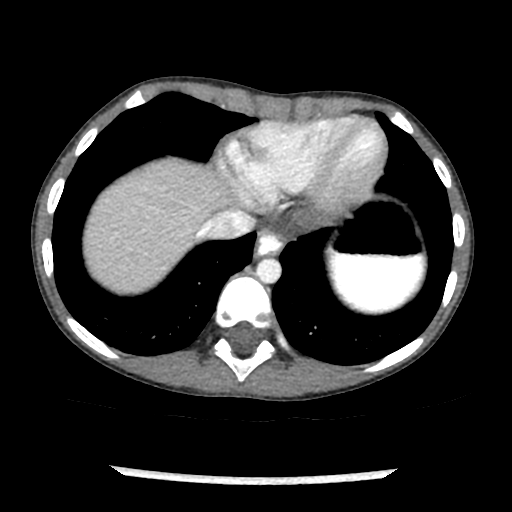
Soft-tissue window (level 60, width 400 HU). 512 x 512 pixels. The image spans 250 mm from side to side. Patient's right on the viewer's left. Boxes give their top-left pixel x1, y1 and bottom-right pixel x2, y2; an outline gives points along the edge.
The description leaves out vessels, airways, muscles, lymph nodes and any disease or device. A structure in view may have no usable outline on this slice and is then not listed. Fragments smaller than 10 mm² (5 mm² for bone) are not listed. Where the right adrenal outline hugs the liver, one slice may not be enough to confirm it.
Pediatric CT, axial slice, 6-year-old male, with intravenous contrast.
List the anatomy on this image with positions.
Right lung: outline [168, 92, 188, 96, 225, 112, 242, 114, 251, 121, 226, 131, 204, 159, 164, 151, 135, 163, 101, 186, 89, 202, 79, 228, 79, 262, 85, 277, 111, 298, 139, 300, 159, 290, 195, 250, 211, 242, 237, 240, 248, 235, 253, 235, 254, 239, 249, 262, 223, 282, 209, 318, 191, 341, 178, 349, 161, 353, 133, 353, 95, 335, 66, 306, 54, 272, 54, 215, 78, 159, 98, 135, 123, 112]
Liver: outline [163, 159, 194, 164, 213, 162, 220, 180, 239, 206, 231, 205, 210, 214, 195, 231, 193, 244, 153, 286, 138, 293, 114, 291, 95, 278, 86, 262, 83, 242, 90, 213, 98, 198, 119, 179]
Heart: outline [338, 115, 365, 116, 375, 121, 385, 136, 387, 152, 373, 187, 330, 223, 300, 233, 274, 229, 253, 216, 222, 180, 216, 166, 216, 151, 222, 139, 232, 132, 261, 123]
Spinal canal: x1=230 y1=324 x2=258 y2=353
Esophagus: x1=254 y1=230 x2=286 y2=260
Stomach: outline [375, 196, 387, 196, 410, 213, 424, 245, 425, 269, 419, 288, 404, 304, 382, 313, 363, 313, 345, 305, 335, 294, 327, 269, 327, 248, 341, 219, 356, 205]
Bones: x1=42 y1=239 x2=52 y2=275; x1=47 y1=179 x2=63 y2=213; outline [69, 318, 74, 320, 102, 342, 117, 357, 108, 357, 89, 346, 72, 330, 67, 322]; x1=75 y1=128 x2=96 y2=155; x1=126 y1=91 x2=144 y2=107; outline [221, 339, 225, 340, 229, 345, 231, 355, 240, 360, 251, 358, 255, 354, 258, 346, 264, 340, 267, 341, 273, 347, 273, 351, 270, 353, 271, 355, 268, 358, 258, 364, 240, 381, 236, 373, 228, 364, 216, 354, 217, 350, 214, 347]; x1=217 y1=278 x2=270 y2=327; x1=277 y1=333 x2=288 y2=350; outline [419, 338, 422, 339, 422, 342, 407, 357, 382, 369, 375, 371, 365, 370, 379, 363, 388, 355]; x1=391 y1=112 x2=412 y2=133; x1=434 y1=158 x2=451 y2=187; x1=443 y1=271 x2=457 y2=305; x1=453 y1=214 x2=464 y2=246
Skin surface: outline [173, 77, 212, 78, 271, 92, 361, 92, 398, 105, 422, 125, 455, 173, 473, 232, 471, 270, 464, 292, 441, 332, 423, 353, 401, 369, 350, 391, 309, 400, 270, 401, 190, 395, 154, 387, 107, 367, 64, 333, 44, 299, 33, 261, 32, 220, 40, 190, 65, 148, 100, 110, 138, 84]